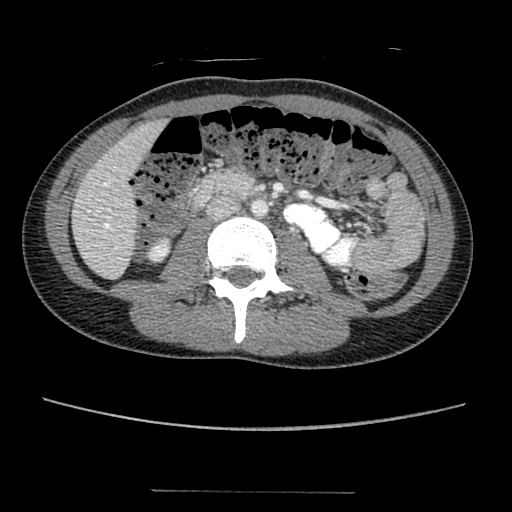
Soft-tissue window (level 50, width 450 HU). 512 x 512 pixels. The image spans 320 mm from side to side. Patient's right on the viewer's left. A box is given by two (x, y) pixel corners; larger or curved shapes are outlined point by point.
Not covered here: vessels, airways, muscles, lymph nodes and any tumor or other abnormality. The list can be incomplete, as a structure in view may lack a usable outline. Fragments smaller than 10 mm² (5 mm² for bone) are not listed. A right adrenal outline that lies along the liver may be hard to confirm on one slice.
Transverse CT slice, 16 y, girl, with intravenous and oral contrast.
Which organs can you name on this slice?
Liver, duodenum, small intestine, large intestine and right kidney.
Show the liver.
Outline (167, 117) (168, 122) (128, 179) (135, 207) (135, 235) (129, 262) (119, 277) (106, 279) (88, 267) (76, 246) (71, 221) (76, 192) (90, 168) (115, 142) (139, 126).
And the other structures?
- Duodenum: outline (226, 169) (239, 172) (252, 178) (252, 188) (256, 190) (260, 196) (242, 198) (216, 192) (201, 210) (191, 211) (190, 203) (200, 180) (211, 172)
- Small intestine: outline (395, 171) (405, 175) (407, 187) (418, 199) (425, 215) (421, 255) (402, 269) (367, 270) (357, 266) (334, 269) (312, 250) (305, 234) (284, 219) (287, 205) (310, 203) (319, 207) (345, 234) (364, 240) (373, 239) (385, 228) (385, 214) (376, 200) (365, 195) (364, 188) (371, 180) (384, 179)
- Large intestine: outline (245, 103) (350, 121) (388, 148) (390, 167) (385, 174) (372, 177) (358, 191) (340, 194) (324, 184) (306, 186) (257, 175) (231, 166) (221, 155) (208, 153) (188, 196) (185, 226) (175, 235) (156, 238) (145, 250) (143, 258) (136, 261) (134, 249) (138, 218) (131, 179) (165, 127) (179, 116); (345, 269)-(406, 301)
- Right kidney: (146, 237)-(171, 263)
- Skeleton: outline (233, 218) (248, 218) (261, 223) (267, 229) (275, 247) (275, 272) (289, 288) (278, 292) (269, 290) (262, 297) (254, 297) (248, 302) (245, 334) (239, 342) (234, 337) (236, 318) (233, 304) (229, 298) (218, 296) (210, 282) (218, 277) (237, 288) (244, 288) (261, 279) (265, 273) (246, 265) (216, 267) (208, 258) (210, 235) (217, 226)
- Outer skin contour: outline (194, 76) (250, 80) (307, 78) (329, 82) (387, 108) (429, 143) (461, 192) (473, 236) (471, 268) (465, 289) (451, 314) (431, 335) (388, 359) (335, 369) (295, 369) (243, 359) (162, 357) (113, 347) (71, 328) (43, 303) (30, 282) (22, 251) (25, 209) (42, 172) (73, 136) (101, 115) (152, 88)